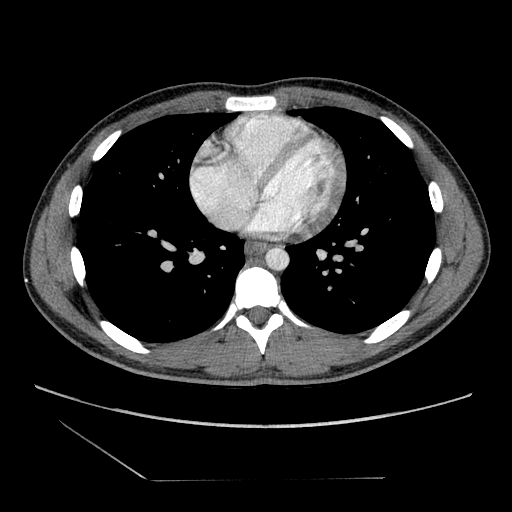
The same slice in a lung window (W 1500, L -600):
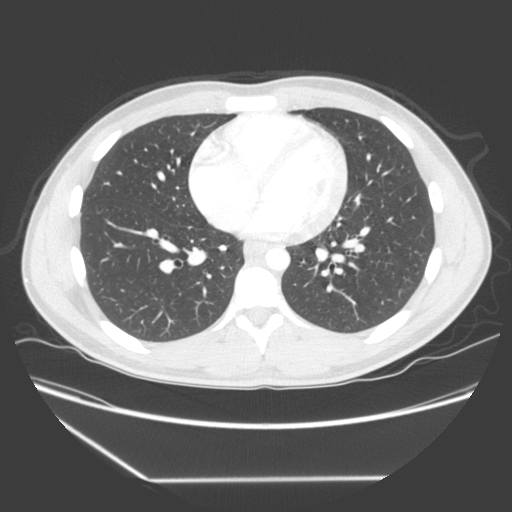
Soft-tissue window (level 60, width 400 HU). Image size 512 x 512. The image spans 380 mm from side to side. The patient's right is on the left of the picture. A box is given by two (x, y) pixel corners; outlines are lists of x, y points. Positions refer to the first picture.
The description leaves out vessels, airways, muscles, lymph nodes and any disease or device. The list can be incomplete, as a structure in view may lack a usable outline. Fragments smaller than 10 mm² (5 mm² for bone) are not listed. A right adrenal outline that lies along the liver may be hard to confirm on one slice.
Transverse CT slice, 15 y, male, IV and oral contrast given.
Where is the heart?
Outline (250, 112) (279, 113) (303, 119) (330, 135) (341, 149) (346, 174) (341, 201) (331, 220) (308, 239) (282, 243) (239, 237) (215, 226) (192, 196) (190, 169) (202, 144) (215, 131).
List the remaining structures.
Spinal canal: (246, 306)-(268, 323)
Right lung: outline (180, 114) (233, 115) (197, 148) (189, 166) (187, 186) (193, 203) (207, 222) (243, 242) (243, 264) (235, 276) (233, 292) (225, 310) (208, 327) (180, 339) (146, 341) (115, 325) (94, 300) (80, 250) (80, 209) (84, 191) (96, 166) (119, 138) (153, 120) with a hole (152, 227) (158, 232) (157, 238) (144, 233) with a hole (162, 237) (178, 250) (165, 250) (159, 244) with a hole (193, 247) (206, 253) (205, 260) (196, 266) (187, 262) (185, 252) with a hole (164, 259) (172, 259) (176, 266) (168, 274) (159, 268)
Left lung: outline (325, 107) (342, 108) (378, 120) (409, 151) (427, 188) (433, 211) (435, 241) (417, 288) (396, 313) (372, 327) (353, 333) (331, 331) (311, 323) (293, 310) (282, 293) (282, 275) (290, 263) (287, 248) (322, 232) (338, 213) (346, 193) (348, 170) (342, 146) (323, 127) (296, 113) with a hole (365, 226) (370, 230) (361, 236) (359, 231) with a hole (353, 237) (364, 246) (361, 252) (351, 252) (342, 245) with a hole (318, 247) (328, 251) (328, 257) (322, 262) (315, 255) with a hole (333, 253) (340, 253) (344, 260) (333, 262) with a hole (335, 267) (340, 267) (342, 272) (336, 274) (333, 271) with a hole (323, 269) (329, 269) (330, 272) (323, 276) (321, 274)
Esophagus: (245, 241)-(265, 256)
Skeleton: (68, 186)-(81, 215); (70, 248)-(85, 284); outline (117, 131) (119, 131) (120, 133) (110, 147) (101, 157) (98, 159) (94, 159) (93, 155) (97, 147) (105, 139); outline (104, 321) (112, 324) (134, 338) (143, 348) (147, 350) (147, 352) (134, 352) (113, 340) (104, 331) (101, 325) (101, 323); outline (253, 267) (262, 268) (273, 276) (276, 281) (277, 293) (280, 300) (284, 302) (289, 311) (304, 325) (296, 324) (285, 315) (276, 304) (274, 306) (254, 305) (251, 307) (239, 308) (220, 328) (216, 328) (226, 317) (230, 306) (236, 302) (236, 283) (239, 275) (245, 270); (226, 96)-(275, 110); outline (274, 314) (279, 314) (282, 317) (282, 323) (271, 331) (265, 344) (264, 351) (262, 353) (259, 350) (258, 345) (252, 336) (247, 331) (238, 326) (236, 323) (236, 318) (240, 315) (244, 316) (255, 329) (260, 330) (267, 325) (268, 320); outline (402, 311) (408, 312) (408, 316) (400, 327) (382, 340) (373, 343) (366, 342) (366, 340) (381, 324); outline (382, 117) (386, 117) (397, 124) (408, 135) (412, 142) (412, 145) (406, 145) (384, 123); outline (437, 248) (441, 254) (440, 265) (435, 276) (429, 282) (425, 274) (426, 267) (432, 252); (429, 182)-(443, 211)
Outer skin contour: outline (304, 76) (352, 82) (395, 102) (433, 132) (469, 181) (485, 219) (489, 260) (473, 295) (447, 325) (408, 353) (347, 379) (305, 386) (268, 384) (240, 388) (172, 383) (120, 371) (77, 347) (47, 321) (30, 298) (24, 282) (22, 262) (26, 235) (34, 209) (53, 172) (95, 124) (121, 106) (170, 86) (193, 82) (263, 84)